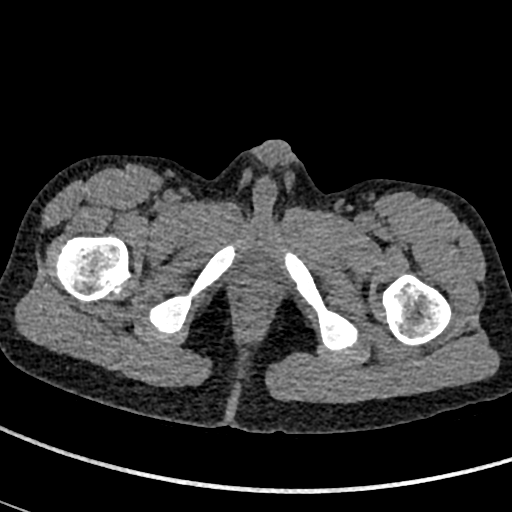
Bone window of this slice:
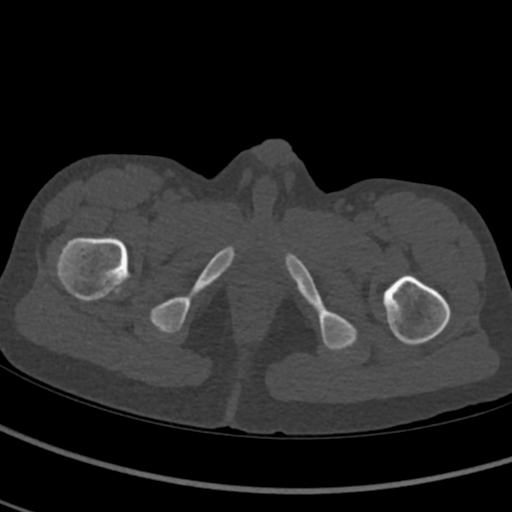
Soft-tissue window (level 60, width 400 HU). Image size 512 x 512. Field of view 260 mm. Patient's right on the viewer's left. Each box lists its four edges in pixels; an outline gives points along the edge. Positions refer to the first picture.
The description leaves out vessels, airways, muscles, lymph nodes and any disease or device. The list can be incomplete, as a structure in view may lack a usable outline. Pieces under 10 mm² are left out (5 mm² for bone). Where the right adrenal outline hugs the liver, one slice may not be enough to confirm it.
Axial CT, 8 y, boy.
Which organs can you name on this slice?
Prostate, right proximal femur and left proximal femur.
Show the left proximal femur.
Outline (403, 274) (411, 274) (439, 292) (449, 304) (451, 311) (449, 322) (441, 333) (425, 343) (414, 346) (400, 342) (393, 335) (381, 299) (382, 292).
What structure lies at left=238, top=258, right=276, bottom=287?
Prostate.
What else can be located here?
- Right proximal femur: outline (77, 236) (115, 236) (124, 242) (127, 247) (128, 269) (131, 276) (120, 292) (95, 301) (81, 301) (64, 289) (56, 275) (56, 261) (62, 246) (69, 239)
- Other bones: outline (228, 246) (233, 248) (234, 253) (231, 263) (216, 279) (191, 297) (190, 306) (180, 328) (171, 333) (159, 330) (150, 320) (151, 310) (169, 299) (178, 296) (187, 296) (209, 261) (220, 250); outline (288, 253) (293, 254) (305, 266) (325, 308) (339, 315) (355, 328) (356, 339) (351, 345) (338, 350) (330, 349) (325, 345) (320, 330) (318, 313) (301, 294) (286, 266) (285, 257)
- Skin surface: outline (267, 141) (287, 145) (315, 182) (325, 189) (337, 190) (374, 179) (400, 180) (449, 190) (476, 210) (510, 276) (510, 395) (427, 419) (369, 431) (324, 435) (251, 433) (182, 425) (114, 409) (44, 383) (1, 356) (1, 267) (10, 254) (28, 207) (52, 177) (79, 160) (113, 154) (166, 158) (209, 175) (244, 151)